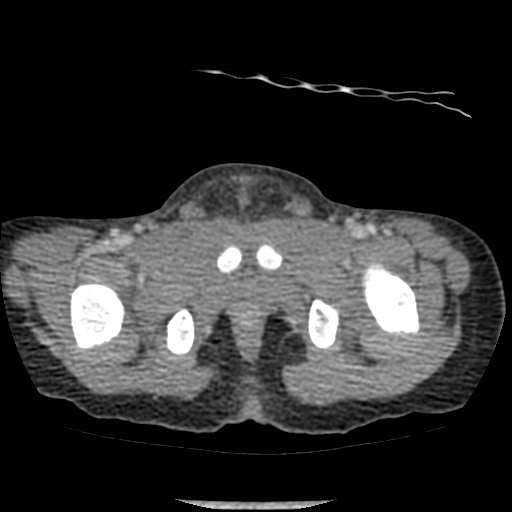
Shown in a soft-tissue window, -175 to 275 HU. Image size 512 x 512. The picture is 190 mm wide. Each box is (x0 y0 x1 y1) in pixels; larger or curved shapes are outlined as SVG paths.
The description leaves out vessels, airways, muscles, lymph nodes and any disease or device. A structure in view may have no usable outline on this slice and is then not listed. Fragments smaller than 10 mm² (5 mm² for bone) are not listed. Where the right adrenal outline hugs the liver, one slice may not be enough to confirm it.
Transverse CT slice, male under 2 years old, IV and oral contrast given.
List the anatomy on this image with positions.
Rectum at (233 304 261 333). Prostate: (234 272 263 300). The right proximal femur is at outline M90 284L111 289L122 305L123 317L119 331L114 337L96 345L80 347L76 342L72 327L71 298L78 287Z. Left proximal femur at outline M374 270H381L397 276L411 289L415 299L419 326L416 331L390 332L383 329L374 318L365 300L364 293L366 279Z. The other bones are at (166 309 194 354); (217 247 240 271); (257 245 281 269); (308 300 338 348). Skin surface at outline M226 163L281 168L303 177L342 202L435 214L457 221L477 234L495 259L506 291L507 305L489 359L468 396L456 407L441 413L387 419L339 434L308 435L256 424H240L206 433L178 432L95 417L43 391L30 375L1 308V303H4L0 272L1 223L28 216L115 217L138 214L159 204L194 174Z.